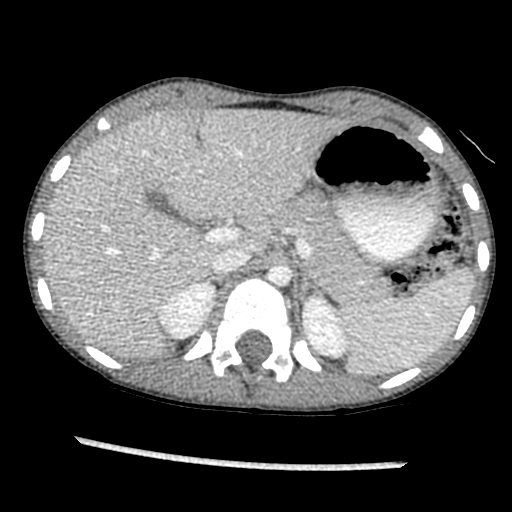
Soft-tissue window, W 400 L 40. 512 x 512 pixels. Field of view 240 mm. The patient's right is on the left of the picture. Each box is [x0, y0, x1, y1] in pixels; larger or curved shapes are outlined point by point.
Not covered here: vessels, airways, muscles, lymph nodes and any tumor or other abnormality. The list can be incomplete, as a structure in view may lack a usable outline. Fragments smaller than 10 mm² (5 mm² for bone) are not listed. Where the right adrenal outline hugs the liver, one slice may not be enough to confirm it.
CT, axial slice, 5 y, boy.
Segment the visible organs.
Vertebral canal: [236, 330, 271, 362]. The liver is at outline 174,108 340,115 347,121 325,137 293,195 255,239 220,250 210,261 203,279 181,287 162,304 159,323 169,335 179,339 175,349 157,358 131,359 95,346 66,319 46,266 46,223 58,186 86,148 132,120 with a hole 149,188 164,194 181,211 182,219 175,220 156,209 145,195; area 95.8 cm². Gallbladder at outline 149,189 157,191 164,195 167,201 180,211 182,214 181,219 175,219 156,208 150,202 146,195 146,192; area 1.1 cm². The spleen is at outline 455,266 464,266 471,271 472,284 464,308 446,338 413,363 379,373 354,373 347,362 350,340 339,310 381,300 409,299; area 18.2 cm². Stomach at outline 355,123 379,126 401,135 429,157 437,173 441,191 437,221 423,245 404,259 381,262 366,254 349,236 331,194 315,175 314,161 325,140 336,130; area 27.9 cm². The pancreas is at outline 308,188 318,188 323,193 335,223 350,245 367,263 385,275 389,290 387,298 353,305 338,303 329,296 316,277 313,250 307,238 297,229 283,230 276,226 276,219 283,208; area 12.8 cm². Large bowel at outline 440,168 455,186 461,200 469,229 469,253 464,259 421,284 411,295 396,297 391,292 386,268 412,258 427,244 436,231 444,203; area 8.9 cm². Left adrenal at [303, 276, 328, 303]. The right kidney is at [158, 281, 215, 338]; area 4.9 cm². Left kidney at [302, 295, 347, 356]; area 4.3 cm². Bone: [31, 212, 44, 239]; [37, 278, 52, 309]; [51, 156, 70, 181]; [86, 346, 120, 368]; [98, 118, 109, 129]; [184, 331, 211, 360]; outline 250,279 265,282 283,298 286,324 290,329 288,350 292,362 290,373 284,381 278,381 276,372 262,365 272,353 272,343 266,334 254,328 245,330 234,342 240,363 227,365 220,376 214,371 211,357 215,349 218,327 224,319 226,303 233,290; outline 301,340 305,341 310,354 320,366 321,368 318,371 314,371 303,366 296,358 293,352 294,346 296,342; [381, 368, 420, 388]; [418, 127, 442, 152]; [455, 306, 474, 339]; [462, 183, 479, 210]; [477, 242, 489, 270]. Body surface (skin) at outline 170,77 200,78 262,92 301,92 334,86 370,88 418,109 448,135 470,166 485,198 493,227 495,268 481,320 466,347 446,369 418,389 370,407 308,416 217,411 165,403 125,389 89,369 56,341 33,303 24,265 24,223 36,184 60,146 100,107 134,88.